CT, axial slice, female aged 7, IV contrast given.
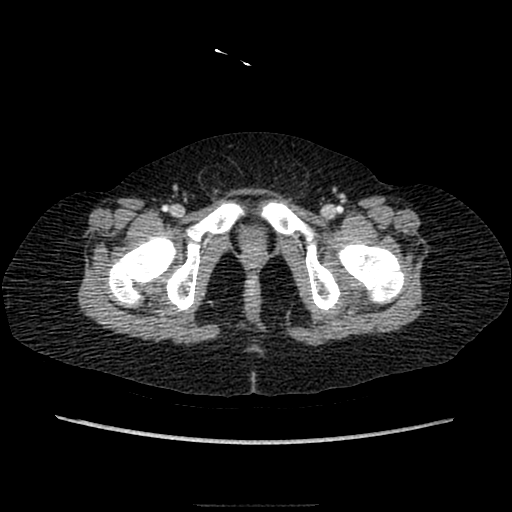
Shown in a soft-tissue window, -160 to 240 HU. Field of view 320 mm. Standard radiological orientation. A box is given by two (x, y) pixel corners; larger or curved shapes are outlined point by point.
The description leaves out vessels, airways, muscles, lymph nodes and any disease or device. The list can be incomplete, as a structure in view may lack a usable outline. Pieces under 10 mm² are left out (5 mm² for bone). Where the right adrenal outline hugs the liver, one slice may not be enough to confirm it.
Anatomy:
Right proximal femur: outline (157, 238) (168, 239) (173, 244) (174, 254) (171, 261) (153, 278) (146, 281) (136, 279) (131, 281) (131, 287) (140, 295) (137, 303) (128, 304) (119, 300) (114, 295) (109, 284) (111, 268) (129, 252); 9.5 cm²
Urinary bladder: (238, 224)-(267, 258); 3.3 cm²
Rectum: (246, 274)-(258, 300); 1.1 cm²
Left proximal femur: (340, 245)-(403, 303); 9.6 cm²
Other bones: outline (190, 243) (195, 243) (199, 246) (198, 249) (200, 261) (196, 275) (193, 302) (186, 309) (181, 309) (168, 297) (167, 280) (177, 269) (185, 263) (188, 257) (188, 245); outline (226, 203) (235, 204) (242, 211) (236, 216) (228, 229) (220, 233) (212, 233) (209, 230) (205, 231) (200, 236) (199, 241) (192, 239) (188, 235) (188, 230) (192, 229) (193, 226); outline (270, 203) (283, 204) (289, 209) (312, 234) (311, 239) (308, 240) (308, 236) (300, 229) (295, 229) (290, 234) (278, 231) (270, 221) (262, 215) (264, 207); outline (311, 244) (315, 246) (315, 254) (318, 262) (330, 271) (329, 272) (340, 292) (337, 301) (332, 307) (329, 307) (326, 310) (318, 307) (314, 303) (312, 297) (311, 284) (309, 282) (309, 274) (307, 271) (305, 260) (308, 246)
Skin surface: outline (235, 132) (274, 132) (303, 138) (358, 161) (390, 184) (426, 184) (453, 195) (479, 216) (510, 258) (510, 297) (504, 308) (457, 354) (443, 363) (350, 387) (307, 394) (188, 395) (73, 367) (45, 357) (18, 340) (1, 297) (1, 276) (29, 230) (51, 206) (78, 192) (109, 189) (136, 169) (188, 144)